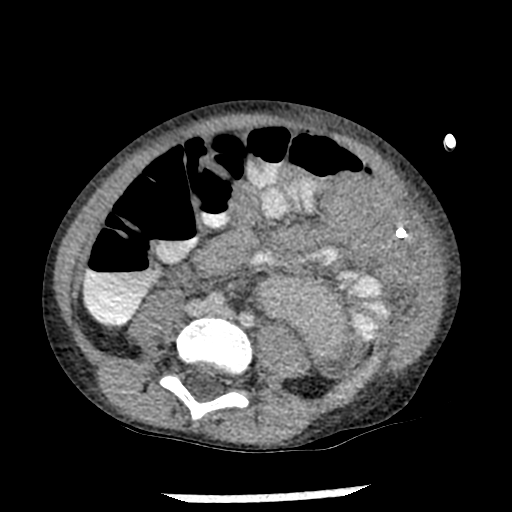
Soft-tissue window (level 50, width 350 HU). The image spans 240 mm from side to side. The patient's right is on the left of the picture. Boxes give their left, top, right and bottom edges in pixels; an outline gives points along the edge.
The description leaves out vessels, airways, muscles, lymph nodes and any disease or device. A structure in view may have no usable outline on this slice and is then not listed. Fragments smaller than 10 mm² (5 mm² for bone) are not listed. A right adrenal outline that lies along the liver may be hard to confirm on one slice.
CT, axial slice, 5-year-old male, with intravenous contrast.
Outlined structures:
Small intestine: outline (264, 125) (309, 130) (346, 146) (398, 194) (419, 230) (422, 263) (411, 300) (402, 314) (377, 334) (357, 363) (339, 377) (324, 375) (317, 368) (318, 365) (338, 364) (347, 356) (351, 346) (351, 324) (346, 303) (331, 277) (323, 270) (316, 267) (251, 266) (218, 274) (196, 272) (179, 286) (166, 285) (161, 281) (166, 268) (189, 260) (200, 245) (232, 226) (238, 187) (245, 177) (249, 159) (246, 134). Large intestine: outline (215, 133) (237, 134) (244, 142) (246, 154) (244, 172) (236, 186) (227, 222) (218, 228) (202, 228) (180, 261) (162, 263) (154, 283) (126, 322) (112, 326) (97, 322) (84, 304) (83, 279) (90, 249) (112, 204) (130, 180) (160, 153) (182, 140); outline (272, 274) (312, 278) (324, 283) (337, 294) (344, 305) (349, 324) (348, 348) (339, 361) (332, 364) (318, 362) (296, 330) (260, 308) (254, 295) (254, 285) (259, 279). The skeleton is at outline (166, 376) (176, 377) (198, 403) (210, 402) (231, 392) (241, 394) (248, 402) (244, 407) (226, 406) (222, 408) (213, 409) (194, 419) (192, 417) (190, 409) (183, 400) (160, 383) (161, 379); outline (203, 318) (222, 319) (241, 330) (251, 349) (251, 357) (245, 368) (236, 372) (214, 361) (201, 359) (187, 361) (181, 357) (177, 345) (179, 335) (192, 322). The outer skin contour is at outline (248, 99) (285, 101) (325, 110) (351, 120) (385, 140) (420, 173) (439, 200) (455, 236) (461, 267) (459, 300) (453, 321) (409, 401) (393, 416) (375, 425) (281, 452) (216, 449) (151, 435) (121, 423) (90, 401) (67, 376) (48, 340) (42, 309) (44, 269) (52, 240) (68, 209) (93, 176) (125, 146) (170, 118) (209, 104).